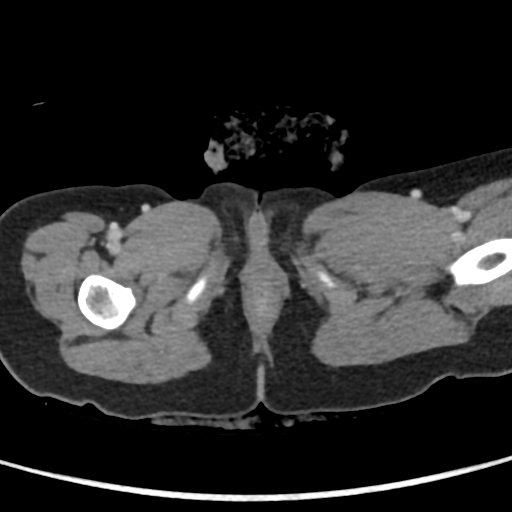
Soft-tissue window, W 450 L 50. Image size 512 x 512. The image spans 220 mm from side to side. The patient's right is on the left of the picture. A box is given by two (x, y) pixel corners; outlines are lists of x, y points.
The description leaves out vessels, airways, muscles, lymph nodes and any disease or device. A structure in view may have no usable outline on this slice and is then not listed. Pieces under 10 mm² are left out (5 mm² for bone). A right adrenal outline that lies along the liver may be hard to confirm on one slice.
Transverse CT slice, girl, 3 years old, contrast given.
Structures:
| Structure | Location |
|---|---|
| Right proximal femur | (77, 275)-(135, 328) |
| Rectum | (252, 287)-(268, 315) |
| Left proximal femur | (446, 238)-(511, 285) |
| Other bones | (188, 279)-(204, 300) |
| Skin surface | outline (504, 148) (510, 148) (511, 153) (510, 375) (447, 379) (414, 397) (368, 411) (303, 413) (290, 407) (258, 404) (246, 407) (237, 415) (138, 421) (109, 415) (89, 403) (72, 405) (43, 397) (1, 369) (0, 214) (1, 210) (20, 200) (50, 190) (95, 184) (143, 184) (185, 200) (197, 198) (208, 187) (229, 185) (253, 206) (265, 208) (304, 187) (317, 188) (339, 197) (377, 178) |